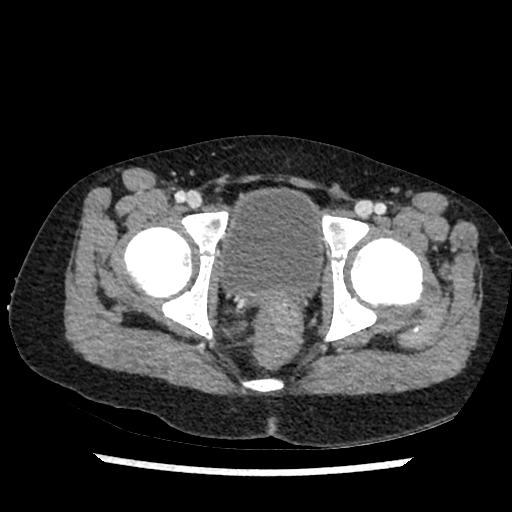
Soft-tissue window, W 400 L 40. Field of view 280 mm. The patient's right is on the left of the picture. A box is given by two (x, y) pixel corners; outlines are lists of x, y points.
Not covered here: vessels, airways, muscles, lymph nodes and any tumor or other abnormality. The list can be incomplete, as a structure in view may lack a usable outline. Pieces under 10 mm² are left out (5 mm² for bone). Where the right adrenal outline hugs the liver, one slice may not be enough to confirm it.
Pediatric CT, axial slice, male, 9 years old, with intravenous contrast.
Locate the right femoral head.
Outline (152, 227) (166, 227) (176, 232) (187, 243) (191, 255) (190, 275) (185, 284) (175, 293) (162, 297) (148, 295) (138, 289) (129, 279) (124, 268) (124, 254) (131, 239) (139, 232); 11.4 cm².
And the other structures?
- Urinary bladder: outline (265, 188) (296, 190) (310, 199) (319, 214) (322, 261) (314, 292) (304, 304) (287, 293) (277, 291) (258, 297) (236, 295) (222, 283) (222, 241) (236, 203) (244, 194); 29.4 cm²
- Rectum: outline (271, 298) (284, 298) (294, 302) (301, 311) (303, 324) (302, 342) (299, 349) (284, 366) (276, 370) (260, 365) (253, 355) (258, 311) (261, 305); 8.9 cm²
- Left femoral head: outline (383, 236) (394, 238) (407, 246) (420, 262) (421, 294) (413, 303) (374, 304) (359, 297) (354, 289) (351, 269) (357, 252) (366, 244); 12.1 cm²
- Other bones: outline (221, 211) (227, 213) (227, 220) (224, 232) (215, 244) (212, 254) (213, 262) (206, 302) (207, 319) (211, 328) (211, 337) (209, 338) (166, 316) (162, 306) (191, 290) (199, 274) (200, 257) (212, 255) (207, 250) (200, 252) (198, 244) (188, 233) (182, 220) (195, 214); (244, 379)-(282, 391); outline (325, 215) (347, 218) (367, 225) (368, 230) (365, 235) (347, 251) (342, 273) (345, 288) (350, 296) (371, 310) (376, 316) (371, 325) (333, 340) (326, 339) (333, 315) (332, 261) (339, 262) (344, 258) (331, 254) (330, 245) (325, 239) (322, 228) (322, 219)
- Skin surface: outline (246, 135) (314, 140) (422, 176) (478, 204) (510, 236) (510, 298) (487, 363) (470, 394) (451, 418) (411, 435) (339, 449) (314, 449) (270, 439) (207, 439) (178, 431) (141, 411) (86, 399) (42, 377) (24, 360) (10, 324) (10, 297) (38, 230) (62, 195) (85, 176) (117, 162) (207, 140)